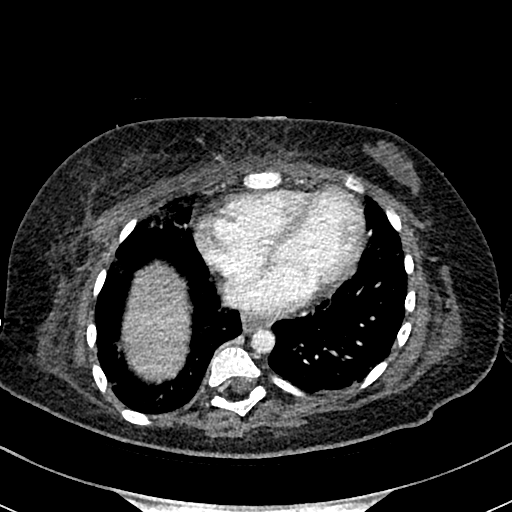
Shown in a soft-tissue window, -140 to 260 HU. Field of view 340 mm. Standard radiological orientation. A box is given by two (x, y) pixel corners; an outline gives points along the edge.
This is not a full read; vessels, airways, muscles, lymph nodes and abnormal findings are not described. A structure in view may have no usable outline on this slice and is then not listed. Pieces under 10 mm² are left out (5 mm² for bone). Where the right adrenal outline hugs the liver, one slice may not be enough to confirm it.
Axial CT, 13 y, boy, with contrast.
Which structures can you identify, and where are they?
[{"structure": "spinal canal", "location": ["(232, 378)-(248, 393)"]},
{"structure": "right lung", "location": ["outline (170, 221) (178, 229) (188, 230) (191, 234) (207, 268) (207, 279) (215, 288) (218, 311) (236, 311) (241, 331) (215, 348) (197, 389) (185, 403) (167, 411) (145, 413) (129, 407) (116, 395) (113, 389) (116, 383) (100, 364) (96, 303) (108, 276) (123, 271) (117, 251) (134, 229) (142, 222) (148, 229) (161, 229) with a hole (154, 256) (166, 258) (186, 275) (195, 305) (191, 352) (186, 367) (171, 388) (168, 385) (147, 386) (134, 378) (123, 361) (117, 358) (113, 345) (119, 333) (127, 328) (120, 315) (131, 274)", "(174, 208)-(189, 223)"]},
{"structure": "left lung", "location": ["outline (368, 199) (380, 207) (399, 237) (407, 278) (403, 319) (389, 353) (363, 378) (337, 389) (307, 391) (270, 367) (268, 357) (276, 343) (272, 326) (280, 320) (312, 313) (356, 272) (372, 235) (364, 214)"]},
{"structure": "heart", "location": ["outline (323, 186) (350, 192) (361, 208) (364, 241) (352, 270) (290, 310) (268, 311) (225, 303) (196, 243) (194, 229) (199, 219) (241, 196) (276, 189) (314, 194)"]},
{"structure": "esophagus", "location": ["(242, 312)-(274, 331)"]},
{"structure": "liver", "location": ["outline (153, 261) (167, 262) (176, 269) (187, 290) (191, 310) (185, 359) (178, 372) (161, 383) (149, 383) (135, 373) (126, 358) (122, 339) (124, 313) (134, 276)"]},
{"structure": "skeleton", "location": ["(86, 324)-(95, 347)", "(92, 365)-(106, 391)", "(93, 270)-(105, 295)", "(120, 220)-(135, 240)", "(122, 410)-(149, 424)", "(209, 348)-(259, 385)", "outline (258, 386) (261, 386) (265, 391) (264, 395) (243, 415) (240, 415) (233, 410) (212, 404) (212, 400) (215, 396) (223, 398) (228, 402) (239, 402) (246, 400) (249, 398) (250, 393)", "(245, 172)-(279, 188)", "(274, 378)-(300, 395)", "(346, 177)-(361, 191)", "outline (383, 362) (386, 364) (384, 370) (371, 383) (362, 387) (370, 372) (377, 365)", "(386, 211)-(401, 230)", "(397, 323)-(411, 345)", "(405, 255)-(413, 273)", "(405, 291)-(415, 311)"]},
{"structure": "outer skin contour", "location": ["outline (185, 116) (283, 116) (345, 122) (386, 130) (419, 150) (456, 190) (489, 247) (499, 287) (511, 300) (510, 360) (498, 359) (470, 391) (443, 405) (429, 420) (416, 427) (346, 447) (257, 460) (190, 457) (127, 445) (68, 423) (2, 390) (0, 318) (2, 321) (8, 261) (18, 227) (38, 191) (71, 154) (96, 136) (125, 124)"]}]